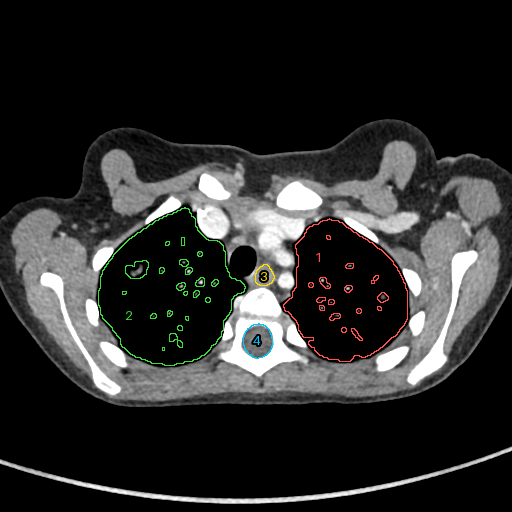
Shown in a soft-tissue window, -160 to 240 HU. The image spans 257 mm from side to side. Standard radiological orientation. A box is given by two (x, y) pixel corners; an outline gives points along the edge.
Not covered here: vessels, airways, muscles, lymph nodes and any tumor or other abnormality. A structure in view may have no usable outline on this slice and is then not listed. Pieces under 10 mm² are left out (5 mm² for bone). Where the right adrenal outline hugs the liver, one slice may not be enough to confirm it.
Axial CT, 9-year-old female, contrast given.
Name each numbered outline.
1: left lung
2: right lung
3: esophagus
4: vertebral canal
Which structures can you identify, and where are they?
Vertebral canal: (243, 323)-(272, 358)
Right lung: outline (184, 207) (189, 209) (197, 229) (207, 239) (217, 240) (223, 245) (229, 275) (240, 280) (245, 288) (231, 300) (231, 310) (223, 321) (221, 336) (204, 355) (174, 365) (151, 363) (122, 347) (120, 339) (102, 318) (98, 305) (100, 276) (113, 254) (129, 238) (155, 220) with a hole (143, 260) (148, 263) (146, 273) (139, 278) (131, 278) (125, 267)
Left lung: outline (329, 218) (342, 222) (381, 249) (397, 267) (407, 290) (407, 319) (397, 334) (370, 355) (355, 355) (350, 361) (319, 355) (308, 344) (313, 338) (302, 336) (296, 321) (283, 307) (296, 286) (298, 256) (295, 244) (309, 226)
Esophagus: (255, 264)-(274, 285)
Bone: outline (45, 272) (55, 274) (61, 278) (63, 283) (63, 302) (71, 325) (94, 363) (111, 381) (120, 388) (118, 392) (111, 394) (98, 387) (94, 382) (90, 365) (66, 325) (60, 306) (60, 300) (57, 294) (49, 286) (42, 285) (40, 281) (42, 274); (85, 299)-(98, 325); (93, 247)-(113, 270); (100, 342)-(126, 366); (146, 197)-(180, 223); (199, 174)-(229, 200); outline (241, 317) (245, 319) (261, 318) (267, 321) (277, 322) (282, 327) (281, 340) (285, 346) (297, 354) (300, 359) (280, 362) (261, 375) (256, 375) (235, 363) (223, 359) (221, 354) (231, 349) (235, 337) (236, 323) with a hole (256, 324) (261, 324) (267, 327) (271, 331) (273, 338) (273, 346) (271, 350) (260, 358) (249, 356) (241, 348) (243, 333) (246, 329); (223, 322)-(232, 340); (235, 288)-(280, 317); (277, 181)-(321, 210); (286, 324)-(305, 346); outline (345, 217) (350, 217) (365, 226) (374, 234) (377, 238) (377, 241) (372, 240) (351, 227) (345, 221); outline (402, 346) (405, 346) (407, 348) (405, 355) (394, 366) (389, 369) (382, 371) (379, 370) (376, 361) (377, 358) (382, 354); (403, 269)-(421, 295); outline (471, 250) (477, 254) (477, 257) (464, 272) (459, 285) (455, 307) (447, 327) (442, 346) (445, 361) (437, 369) (412, 384) (408, 381) (408, 376) (429, 353) (439, 337) (450, 310) (452, 299) (452, 258) (457, 253); (409, 311)-(424, 335)
Body surface (skin): outline (378, 120) (406, 122) (421, 131) (444, 154) (482, 156) (509, 168) (511, 173) (510, 297) (468, 358) (444, 380) (425, 391) (393, 400) (356, 404) (116, 405) (94, 397) (67, 378) (1, 298) (1, 213) (31, 198) (70, 193) (80, 180) (89, 148) (106, 132) (135, 128) (177, 142) (223, 144) (270, 153) (323, 148) (360, 126)